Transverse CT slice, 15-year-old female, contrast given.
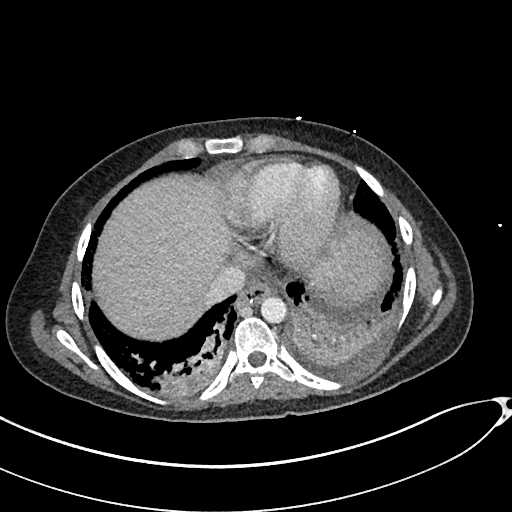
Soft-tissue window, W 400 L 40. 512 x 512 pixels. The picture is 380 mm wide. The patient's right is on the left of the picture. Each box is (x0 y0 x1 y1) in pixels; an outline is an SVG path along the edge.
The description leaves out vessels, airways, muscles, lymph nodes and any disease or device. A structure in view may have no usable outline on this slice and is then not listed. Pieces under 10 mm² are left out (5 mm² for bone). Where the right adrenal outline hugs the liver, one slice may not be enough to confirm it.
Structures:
[{"structure": "right lung", "location": ["outline M193 158L198 160V163L195 166L184 169L180 168L162 170L159 173H156L141 181L128 191L112 207L108 217L102 225L99 234L96 236L95 248L91 253V262L87 264L91 268L88 278L83 272L85 255L87 249L90 246V241L92 238L91 237L95 231L94 226L96 221L111 201L124 187H126L134 179L146 171L154 168H159L169 162H174L178 160H189Z", "outline M228 299L231 300L229 306L235 313L229 336L224 335L227 321L225 313L221 321L214 323L211 332L196 353L174 362L169 369L154 375L146 385L136 382L127 370L110 357L96 336L89 318L90 308L95 303L105 318L124 335L135 340L162 343L183 336L213 306Z with a hole M133 354H137L142 362L139 364Z"]},
{"structure": "liver", "location": ["outline M176 173L208 178L217 188L230 229V260L246 279L238 291L210 307L180 335L164 341H150L122 332L103 312L92 287L93 260L98 239L121 201L147 182Z", "outline M351 229L361 230L373 239L379 254L382 273L378 284L370 293L344 308L324 302L313 290L309 274L335 237Z"]},
{"structure": "heart", "location": ["outline M274 153H300L322 160L334 169L341 187L339 213L326 246L302 272L285 278L260 277L233 261V234L225 201L217 184L205 173L221 162Z"]},
{"structure": "esophagus", "location": ["(241 281 273 306)"]},
{"structure": "spinal canal", "location": ["(248 351 265 367)"]},
{"structure": "left lung", "location": ["outline M362 181L382 203L393 221V225L395 227V236L392 240V244L387 239L380 227L373 221L364 217L354 208V199L356 196V191Z"]},
{"structure": "bones", "location": ["outline M59 330H63L69 335L78 349L96 366V368L91 367L77 353L65 346L58 339L57 333Z", "(72 282 83 318)", "outline M88 224L90 226L89 239L83 256L79 260L77 256L78 242Z", "outline M97 346L101 348L114 365L137 389L149 396L164 402L158 403L142 397L130 391L117 382L108 373L100 362L96 353Z", "outline M247 318L260 320L272 332L277 347L275 357L284 366L281 369L286 375H292L294 371L279 356L282 346L306 371L339 386L335 389H318L296 379H285L271 371L236 373L238 359L230 370L224 387L215 395L202 399V394L220 372L229 353L236 351V329Z with a hole M255 349L266 354L265 363L257 368L252 367L247 361L248 354Z", "(207 139 241 153)", "(251 376 263 388)", "outline M357 168L362 169L376 180L383 192L381 195L371 188L360 175Z", "(399 217 412 243)", "outline M410 268L413 270L415 275V290L409 309L403 321L400 323L404 312L403 296L405 281L407 272Z", "(432 290 441 304)"]},
{"structure": "skin surface", "location": ["outline M264 116L299 118L352 132L388 155L415 182L456 236L469 266L473 307L469 328L459 348L428 372L345 407L278 419L212 423L158 421L117 413L65 395L27 371L8 341L6 310L42 226L65 190L99 161L144 136L184 124Z"]}]